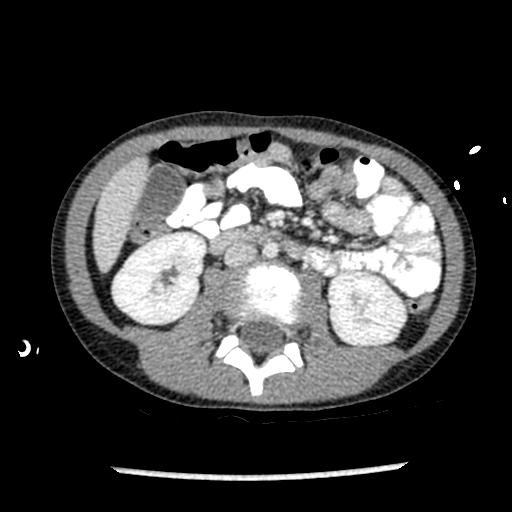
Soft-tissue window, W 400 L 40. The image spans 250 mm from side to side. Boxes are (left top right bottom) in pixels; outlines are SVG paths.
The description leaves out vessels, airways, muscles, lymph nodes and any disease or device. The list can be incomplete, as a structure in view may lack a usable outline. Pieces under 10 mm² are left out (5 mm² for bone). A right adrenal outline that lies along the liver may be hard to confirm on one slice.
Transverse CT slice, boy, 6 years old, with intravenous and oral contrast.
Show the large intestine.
At (128 221 166 243); outline M265 128L269 129L275 138L276 148L273 155L225 168L189 173L160 161L156 154L158 146L168 139H173L181 144H190L208 139L240 136Z; (311 143 342 166); (406 293 433 314).
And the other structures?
- Liver: outline M142 155H145L148 160L145 185L129 215L119 252L111 266L103 272L98 264L94 245V222L98 202L104 188L114 175L125 164Z
- Gallbladder: (135 164 184 221)
- Pancreas: outline M237 230H243L248 232L255 238V241H235L221 254H218L212 250V244L217 239L225 234Z
- Small intestine: outline M358 156L372 158L393 170L428 206L441 248L440 280L435 289L421 295H406L381 274L367 270L347 271L328 277L298 259L286 244L262 240L245 227H234L208 237L190 227H172L168 222L187 195L189 178L232 172L246 166L323 170Z
- Right kidney: outline M183 232L195 236L203 246L200 264L177 281L180 285L191 284L194 291L191 304L182 315L163 323L147 324L132 319L113 301L112 282L118 271L137 250L166 236Z
- Left kidney: outline M354 273L378 276L399 297L405 315L392 340L380 344H353L340 340L334 332L330 313V283L338 276Z
- Skeleton: outline M228 336H235L237 338L238 344L236 346L249 356L252 365L256 369L265 366L275 356L282 355L284 353V347L292 343L295 344L299 350L302 364L300 366L294 364V370L291 372H278L265 376L262 381V392L258 395H252L250 382L246 375L239 368L226 363L222 356L219 357L216 354L224 338Z; (245 266 299 322)
- Outer skin contour: outline M211 110L266 116L309 115L351 124L409 150L448 185L471 232L475 252V287L461 329L446 352L425 374L387 396L331 410L257 412L202 409L172 403L139 389L106 369L85 349L62 311L52 278V230L66 191L83 166L125 132L168 116Z